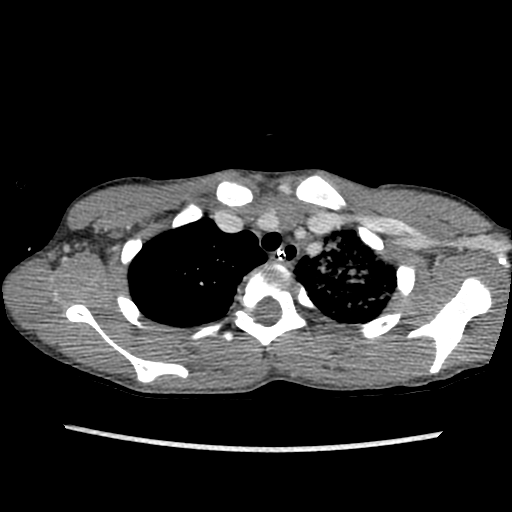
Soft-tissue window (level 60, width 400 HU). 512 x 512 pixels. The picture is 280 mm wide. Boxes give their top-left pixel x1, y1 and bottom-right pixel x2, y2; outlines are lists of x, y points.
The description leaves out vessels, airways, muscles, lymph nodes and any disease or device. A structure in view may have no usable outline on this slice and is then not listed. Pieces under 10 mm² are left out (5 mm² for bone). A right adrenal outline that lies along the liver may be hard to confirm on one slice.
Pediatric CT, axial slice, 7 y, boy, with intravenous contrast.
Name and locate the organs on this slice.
The right lung is at outline [205, 217, 228, 234, 242, 230, 252, 232, 257, 238, 257, 264, 243, 276, 227, 312, 219, 319, 179, 327, 146, 317, 130, 293, 130, 264, 152, 238]. Spinal canal at x1=255 y1=300 x2=279 y2=324. Esophagus at x1=276 y1=242 x2=299 y2=265. Left lung: outline [346, 226, 352, 227, 365, 244, 393, 263, 396, 269, 396, 289, 385, 309, 372, 320, 355, 325, 339, 324, 318, 314, 306, 290, 294, 279, 284, 257, 284, 248, 288, 244, 313, 255, 321, 249, 324, 236]. The skeleton is at outline [75, 304, 84, 306, 100, 329, 123, 350, 143, 360, 180, 365, 187, 371, 187, 375, 183, 377, 173, 373, 166, 373, 157, 375, 151, 381, 141, 381, 138, 379, 137, 372, 133, 364, 123, 354, 110, 345, 94, 327, 86, 322, 72, 322, 66, 317, 65, 313, 67, 309]; outline [120, 297, 127, 298, 135, 305, 138, 312, 135, 318, 139, 323, 138, 326, 129, 321, 121, 311, 118, 303, 118, 299]; x1=121 y1=240 x2=141 y2=262; outline [191, 205, 196, 206, 201, 211, 201, 215, 193, 221, 189, 221, 176, 226, 172, 225, 174, 219]; x1=196 y1=326 x2=218 y2=337; x1=216 y1=182 x2=252 y2=206; outline [258, 273, 268, 285, 276, 285, 275, 287, 280, 291, 289, 293, 295, 312, 304, 321, 301, 327, 285, 331, 267, 344, 263, 344, 256, 337, 239, 327, 235, 322, 238, 318, 236, 315, 238, 311, 245, 312, 253, 319, 255, 324, 266, 327, 274, 325, 282, 318, 281, 306, 271, 295, 265, 295, 251, 308, 243, 303, 245, 288, 250, 279]; x1=276 y1=264 x2=288 y2=275; x1=296 y1=176 x2=344 y2=209; x1=298 y1=287 x2=311 y2=306; x1=359 y1=227 x2=383 y2=249; outline [394, 314, 399, 314, 398, 320, 387, 331, 371, 339, 365, 335, 365, 325, 379, 317]; x1=397 y1=266 x2=414 y2=295; outline [468, 278, 476, 279, 482, 284, 489, 292, 491, 304, 484, 313, 474, 315, 466, 322, 460, 340, 444, 359, 439, 369, 436, 372, 431, 372, 430, 369, 436, 355, 435, 339, 428, 335, 412, 337, 408, 335, 413, 330, 430, 323, 457, 294, 464, 281]. Outer skin contour at outline [227, 169, 319, 169, 368, 185, 399, 183, 435, 188, 467, 200, 509, 229, 510, 301, 487, 360, 448, 379, 416, 387, 330, 391, 276, 382, 239, 394, 148, 394, 127, 389, 53, 359, 33, 346, 14, 327, 1, 299, 1, 280, 51, 237, 65, 211, 79, 195, 117, 178, 169, 179].